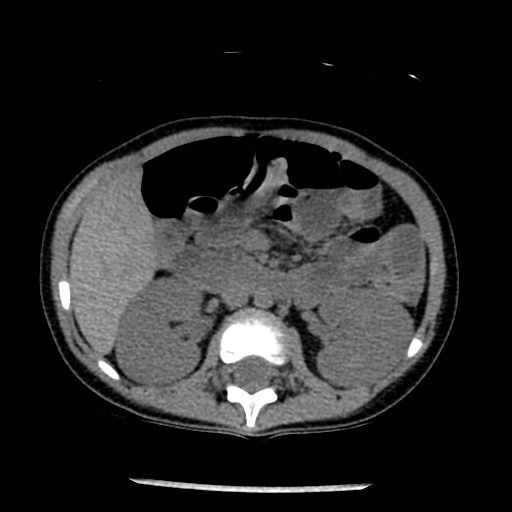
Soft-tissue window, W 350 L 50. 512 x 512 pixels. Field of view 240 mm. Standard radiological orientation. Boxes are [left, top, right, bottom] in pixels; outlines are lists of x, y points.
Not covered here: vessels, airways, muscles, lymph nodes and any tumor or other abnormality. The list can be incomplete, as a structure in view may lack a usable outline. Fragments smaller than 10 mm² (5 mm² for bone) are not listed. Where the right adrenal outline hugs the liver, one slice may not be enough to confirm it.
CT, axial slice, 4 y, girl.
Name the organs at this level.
Vertebral canal, liver, duodenum, small bowel, large bowel, right kidney and left kidney.
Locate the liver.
Outline 131,167 138,168 138,194 151,226 154,271 125,302 111,347 101,353 86,338 74,311 71,295 73,242 82,216 96,194.
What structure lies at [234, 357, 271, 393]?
Vertebral canal.
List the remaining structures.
- Duodenum: outline 185,246 214,252 242,253 265,268 281,270 287,278 286,287 282,291 253,290 230,282 218,292 208,291 172,271 170,260 173,254
- Small bowel: outline 267,135 320,145 339,170 343,184 351,191 364,192 381,184 383,213 377,222 386,227 410,223 420,230 423,237 425,280 415,303 408,300 397,279 387,272 380,272 366,284 332,289 312,308 294,303 283,294 289,286 289,270 312,260 315,251 309,241 279,223 266,222 263,225 271,246 261,251 239,245 207,247 191,239 185,216 190,203 202,197 220,201 243,186 251,175 261,138
- Large bowel: outline 217,135 256,138 249,174 241,184 220,198 200,195 189,201 183,213 174,219 183,222 187,236 171,251 167,266 158,269 153,224 173,220 156,219 147,210 140,189 142,164 172,148; outline 330,150 339,152 361,164 377,176 378,182 375,185 364,189 356,189 347,186 344,181 343,172 331,154; [373, 275, 404, 301]
- Right kidney: outline 162,276 180,278 203,290 200,311 175,326 183,338 200,347 201,358 194,370 182,379 152,386 136,382 122,373 116,359 115,340 128,304 145,285
- Left kidney: outline 354,287 376,290 398,301 407,310 414,332 404,356 383,378 364,385 341,387 327,380 316,367 318,353 330,336 328,325 317,311 329,294
- Bone: [60, 282, 69, 306]; [100, 362, 116, 377]; [221, 322, 279, 362]; outline 231,386 240,388 249,394 254,394 264,389 270,389 273,391 275,398 272,401 265,403 259,409 253,424 249,425 242,405 236,401 230,400 228,397 228,389; [409, 340, 420, 354]
- Body surface (skin): outline 198,116 303,118 346,128 409,164 439,197 451,223 457,250 459,293 455,316 449,334 425,376 378,417 348,429 277,437 238,437 169,427 141,419 105,401 93,393 62,358 44,315 38,283 42,234 56,199 85,166 105,152 161,124